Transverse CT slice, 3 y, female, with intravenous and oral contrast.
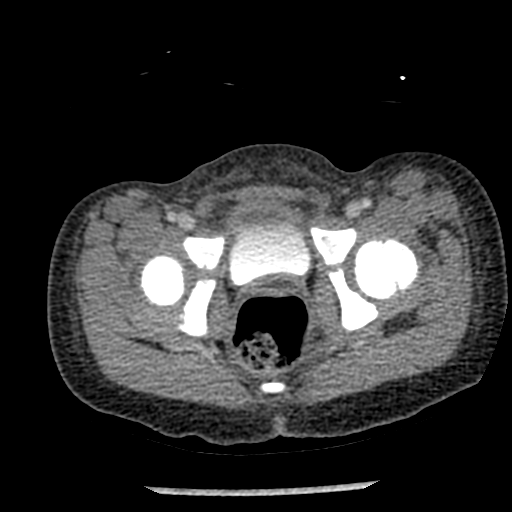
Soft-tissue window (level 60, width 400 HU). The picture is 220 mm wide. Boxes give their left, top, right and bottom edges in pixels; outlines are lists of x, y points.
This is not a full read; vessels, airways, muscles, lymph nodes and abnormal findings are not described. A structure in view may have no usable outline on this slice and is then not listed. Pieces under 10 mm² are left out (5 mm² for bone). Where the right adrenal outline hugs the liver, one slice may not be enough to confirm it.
On this slice:
- Urinary bladder: outline (270, 217) (288, 219) (300, 226) (309, 251) (309, 273) (305, 277) (272, 275) (238, 286) (233, 285) (229, 255) (237, 224) (246, 220)
- Rectum: outline (270, 287) (295, 290) (309, 298) (313, 312) (313, 344) (308, 361) (295, 374) (258, 378) (241, 373) (232, 362) (226, 347) (226, 326) (239, 293)
- Right proximal femur: outline (162, 253) (175, 259) (180, 264) (184, 275) (184, 291) (182, 297) (177, 302) (168, 305) (154, 303) (146, 296) (141, 287) (141, 271) (143, 266) (153, 257)
- Left proximal femur: outline (373, 239) (395, 239) (402, 242) (411, 249) (417, 263) (417, 271) (411, 283) (385, 298) (366, 293) (355, 274) (354, 262) (357, 251) (362, 245)
- Other bones: outline (200, 280) (213, 280) (215, 284) (206, 307) (206, 332) (201, 335) (191, 335) (179, 328) (179, 325) (184, 322) (180, 316) (184, 313) (184, 306) (192, 290) (195, 287) (196, 283); outline (188, 237) (223, 238) (224, 242) (222, 252) (216, 265) (213, 268) (208, 269) (205, 266) (198, 267) (188, 256) (188, 253) (183, 245) (184, 241); left=262, top=382, right=283, bottom=391; outline (313, 227) (330, 231) (347, 229) (354, 230) (356, 233) (355, 241) (341, 262) (335, 264) (327, 264) (325, 262) (323, 256) (318, 251) (314, 243) (311, 234) (311, 229); outline (338, 269) (342, 270) (346, 285) (367, 302) (373, 304) (377, 311) (377, 315) (372, 320) (356, 329) (349, 330) (342, 325) (342, 309) (340, 299) (329, 276) (330, 272) (336, 272)
- Outer skin contour: outline (270, 143) (300, 146) (345, 168) (360, 167) (396, 152) (432, 152) (456, 160) (478, 179) (495, 210) (511, 268) (508, 278) (510, 303) (491, 354) (478, 378) (462, 391) (409, 418) (368, 431) (343, 437) (281, 439) (240, 446) (215, 445) (162, 435) (86, 405) (63, 380) (52, 354) (47, 327) (48, 269) (56, 237) (69, 212) (81, 199) (103, 186) (130, 180) (172, 180) (229, 151)